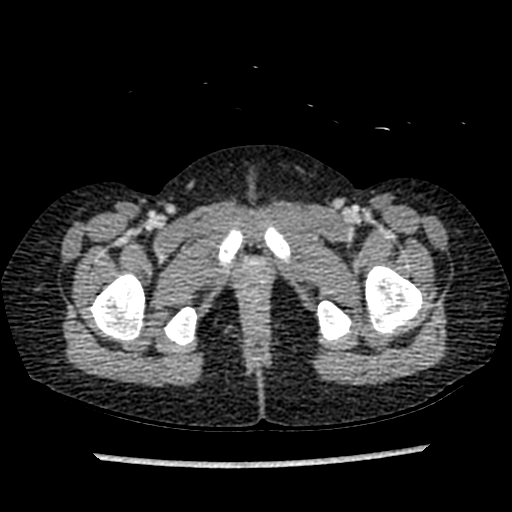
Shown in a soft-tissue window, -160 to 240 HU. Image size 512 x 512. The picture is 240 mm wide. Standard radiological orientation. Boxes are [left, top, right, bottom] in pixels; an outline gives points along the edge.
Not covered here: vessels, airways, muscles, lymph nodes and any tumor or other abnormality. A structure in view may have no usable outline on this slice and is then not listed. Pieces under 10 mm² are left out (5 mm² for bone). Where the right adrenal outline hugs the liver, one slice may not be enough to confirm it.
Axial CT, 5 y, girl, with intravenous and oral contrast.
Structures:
Upper right femur: outline 125,275 135,277 145,295 145,309 140,328 137,334 130,339 120,339 105,331 98,322 93,310 93,305 97,298 118,278; area 5.5 cm²
Rectum: [243, 281, 264, 329]; area 2.0 cm²
Upper left femur: outline 376,266 383,266 391,270 412,284 420,294 420,302 416,309 409,315 396,320 386,330 377,330 373,327 367,306 366,278; area 5.5 cm²
Remaining bones: [165, 307, 196, 344]; [219, 230, 241, 263]; [265, 228, 289, 259]; [317, 301, 350, 340]; [393, 321, 403, 327]
Body surface (skin): outline 249,144 272,144 299,150 358,184 414,178 435,184 455,196 475,218 510,277 510,300 484,364 410,409 366,421 311,428 272,424 191,427 159,423 83,403 38,381 22,358 1,301 1,270 38,216 55,200 82,186 114,182 139,190 154,190 207,154